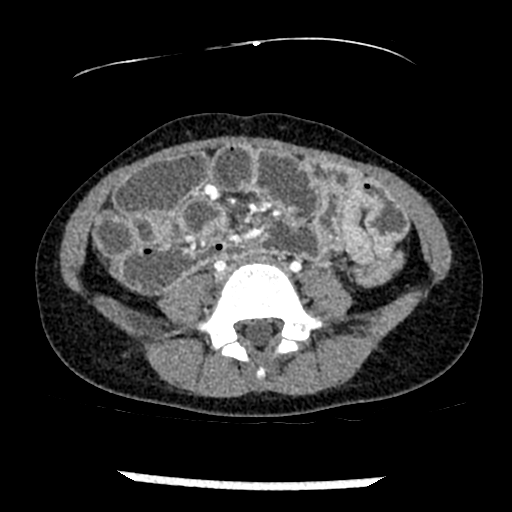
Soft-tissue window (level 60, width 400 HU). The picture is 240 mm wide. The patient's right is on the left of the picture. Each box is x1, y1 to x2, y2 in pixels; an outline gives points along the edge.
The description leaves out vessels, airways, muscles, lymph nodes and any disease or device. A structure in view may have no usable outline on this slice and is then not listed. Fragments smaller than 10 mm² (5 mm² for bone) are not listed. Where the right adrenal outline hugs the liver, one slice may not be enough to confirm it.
Transverse CT slice, 5 y, girl, contrast-enhanced.
Structures:
[{"structure": "small bowel", "location": ["outline [231, 144, 271, 148, 301, 159, 318, 158, 355, 168, 376, 179, 390, 192, 407, 215, 409, 228, 390, 255, 374, 257, 363, 263, 353, 260, 343, 250, 333, 250, 330, 257, 320, 263, 290, 254, 254, 252, 238, 259, 209, 261, 156, 295, 139, 293, 114, 279, 109, 271, 110, 262, 94, 242, 92, 225, 99, 212, 113, 208, 111, 195, 117, 183, 148, 160, 190, 151, 201, 151, 210, 157, 220, 147]"]},
{"structure": "large bowel", "location": ["outline [397, 250, 401, 250, 404, 253, 405, 258, 400, 269, 391, 278, 383, 283, 374, 286, 363, 286, 355, 282, 350, 272, 350, 268, 354, 264, 361, 266, 377, 258, 388, 258]"]},
{"structure": "bone", "location": ["outline [255, 264, 272, 266, 284, 274, 302, 309, 321, 324, 311, 328, 304, 340, 294, 341, 297, 349, 279, 352, 277, 349, 283, 338, 281, 331, 284, 325, 281, 318, 238, 320, 233, 324, 237, 336, 235, 341, 245, 350, 247, 357, 247, 360, 241, 360, 223, 355, 223, 347, 216, 348, 210, 334, 200, 326, 212, 316, 224, 286, 233, 274, 242, 267]", "x1=257 y1=368 x2=263 y2=376"]},
{"structure": "body surface (skin)", "location": ["outline [214, 112, 287, 114, 333, 127, 412, 172, 455, 208, 477, 248, 482, 271, 482, 298, 471, 339, 447, 370, 414, 390, 380, 401, 295, 416, 224, 417, 115, 395, 84, 380, 60, 359, 42, 326, 35, 282, 38, 249, 51, 220, 90, 176, 149, 132, 177, 118]"]}]